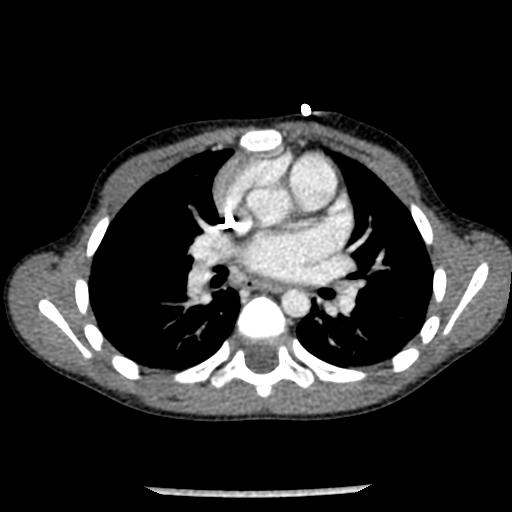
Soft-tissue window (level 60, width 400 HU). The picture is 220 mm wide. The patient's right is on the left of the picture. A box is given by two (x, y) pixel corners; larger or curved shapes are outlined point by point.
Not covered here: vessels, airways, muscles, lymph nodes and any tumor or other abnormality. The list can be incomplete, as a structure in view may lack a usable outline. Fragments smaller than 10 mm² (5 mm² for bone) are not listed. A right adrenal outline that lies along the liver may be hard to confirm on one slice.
Transverse CT slice, boy, 5 years old, with intravenous and oral contrast.
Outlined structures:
The spinal canal is at outline (262, 344) (269, 344) (275, 350) (277, 358) (274, 367) (266, 372) (254, 371) (248, 365) (248, 355) (251, 350) (255, 346). Right lung: outline (222, 148) (231, 151) (213, 189) (222, 219) (194, 242) (191, 251) (193, 273) (198, 280) (205, 280) (216, 265) (228, 270) (229, 282) (240, 298) (234, 329) (217, 351) (195, 365) (175, 371) (144, 367) (115, 349) (94, 319) (88, 289) (92, 258) (115, 213) (144, 182) (184, 156) (205, 149); 42.1 cm². The left lung is at outline (344, 159) (369, 170) (406, 208) (421, 237) (432, 271) (431, 293) (417, 332) (389, 356) (370, 363) (343, 364) (324, 359) (306, 348) (297, 334) (299, 323) (309, 315) (325, 316) (333, 321) (347, 318) (371, 274) (352, 255) (356, 246) (351, 241) (355, 216) (342, 173); 25.6 cm². Thymus: outline (240, 150) (243, 150) (245, 152) (248, 159) (244, 166) (231, 179) (225, 190) (224, 209) (223, 213) (221, 214) (218, 211) (214, 201) (214, 182) (218, 172); 1.6 cm². The esophagus is at (253, 277)-(284, 294). Bones at outline (43, 299) (46, 299) (55, 307) (76, 339) (90, 353) (91, 355) (89, 357) (85, 357) (75, 343) (63, 330) (40, 311) (39, 303); (75, 280)-(88, 313); (84, 324)-(102, 350); (87, 218)-(108, 255); (112, 356)-(138, 379); outline (225, 342) (228, 343) (229, 347) (229, 353) (227, 357) (215, 366) (205, 379) (194, 382) (181, 382) (175, 378) (176, 375) (199, 365) (213, 356); outline (282, 346) (285, 347) (288, 355) (294, 362) (305, 370) (308, 370) (313, 376) (313, 381) (308, 386) (303, 387) (291, 379) (282, 378) (271, 385) (270, 392) (266, 396) (262, 396) (258, 393) (254, 384) (238, 377) (232, 377) (219, 387) (212, 383) (213, 378) (220, 377) (225, 373) (223, 370) (239, 351) (243, 353) (246, 367) (255, 374) (266, 374) (271, 372) (279, 364) (278, 353); outline (258, 297) (267, 298) (279, 308) (285, 321) (283, 330) (277, 335) (253, 338) (240, 331) (238, 321) (244, 307) (249, 302); outline (264, 130) (274, 130) (280, 135) (281, 140) (275, 147) (266, 150) (249, 150) (241, 144) (240, 142) (242, 137) (248, 132); outline (294, 340) (296, 340) (308, 353) (319, 360) (338, 368) (361, 372) (364, 374) (363, 377) (354, 381) (347, 382) (335, 382) (321, 379) (306, 363) (296, 356) (292, 346); (393, 348)-(418, 371); (412, 205)-(432, 243); (421, 316)-(438, 343); (433, 269)-(446, 301); outline (483, 263) (487, 266) (487, 275) (482, 286) (465, 305) (455, 319) (450, 330) (445, 334) (443, 332) (453, 313) (459, 305) (475, 271). Skin surface: outline (311, 109) (340, 113) (389, 134) (413, 155) (447, 205) (510, 238) (511, 272) (507, 300) (510, 304) (498, 326) (482, 343) (405, 397) (362, 415) (321, 421) (216, 423) (169, 419) (122, 405) (54, 371) (20, 342) (1, 301) (4, 280) (22, 258) (59, 237) (76, 222) (99, 174) (116, 154) (146, 135) (178, 124) (208, 119) (275, 116) (297, 110) (307, 116).